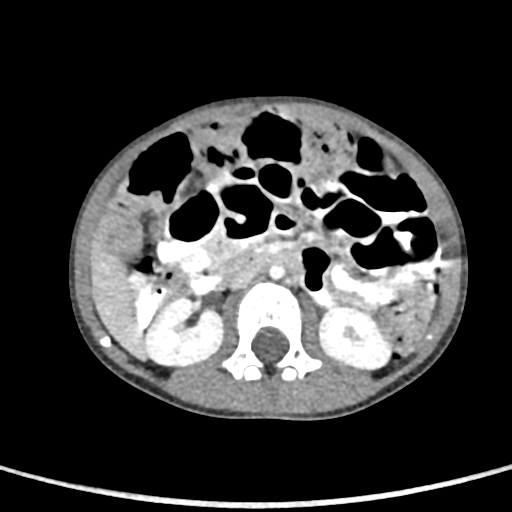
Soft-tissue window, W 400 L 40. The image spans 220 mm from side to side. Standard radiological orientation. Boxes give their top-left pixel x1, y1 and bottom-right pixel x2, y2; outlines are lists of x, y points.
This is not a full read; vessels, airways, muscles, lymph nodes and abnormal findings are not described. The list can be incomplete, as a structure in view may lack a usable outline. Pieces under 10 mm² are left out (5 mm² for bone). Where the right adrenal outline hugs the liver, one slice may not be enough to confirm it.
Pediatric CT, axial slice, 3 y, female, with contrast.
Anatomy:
Liver: outline [92, 239, 124, 265, 133, 312, 141, 330, 145, 361, 138, 359, 120, 345, 106, 329, 97, 313, 90, 280]. Large intestine: outline [266, 105, 289, 114, 341, 122, 378, 141, 391, 155, 393, 165, 385, 172, 367, 172, 349, 165, 341, 173, 321, 180, 311, 180, 292, 165, 270, 160, 239, 161, 207, 173, 190, 186, 162, 217, 155, 243, 157, 259, 163, 264, 178, 264, 188, 287, 183, 294, 161, 306, 144, 331, 136, 314, 126, 264, 92, 236, 106, 198, 138, 152, 159, 136, 184, 126, 244, 114]; outline [421, 280, 436, 281, 441, 286, 435, 309, 414, 350, 404, 360, 393, 363, 391, 358, 394, 349, 382, 333, 376, 321, 376, 315, 383, 307, 398, 302, 411, 284]. Right kidney: outline [182, 297, 187, 298, 193, 305, 193, 312, 185, 320, 184, 326, 188, 329, 194, 327, 205, 309, 214, 310, 223, 323, 222, 341, 212, 355, 198, 362, 181, 366, 161, 365, 148, 356, 145, 335, 161, 309]. The small intestine is at outline [249, 161, 288, 165, 310, 182, 335, 178, 350, 167, 367, 174, 384, 174, 398, 166, 404, 168, 419, 184, 437, 225, 442, 249, 441, 280, 413, 280, 396, 301, 383, 304, 373, 315, 343, 304, 321, 308, 299, 281, 298, 248, 324, 239, 319, 232, 307, 230, 292, 240, 263, 243, 234, 255, 225, 268, 227, 285, 224, 289, 203, 296, 193, 295, 189, 292, 189, 280, 182, 266, 177, 261, 163, 262, 158, 257, 157, 243, 164, 216, 181, 196, 208, 174]. Duodenum at outline [278, 252, 288, 252, 296, 257, 296, 265, 293, 270, 290, 270, 279, 264, 274, 264, 267, 271, 264, 272, 241, 270, 235, 273, 230, 273, 227, 271, 227, 268, 230, 263, 238, 256, 254, 253]. Spinal canal: outline [264, 327, 275, 327, 280, 329, 284, 333, 288, 341, 288, 348, 285, 355, 275, 363, 267, 363, 262, 361, 255, 355, 252, 350, 252, 340, 255, 334, 261, 328]. Left kidney: outline [337, 306, 364, 312, 373, 319, 392, 351, 385, 365, 372, 370, 361, 369, 323, 352, 318, 337, 319, 325, 323, 315]. Bones at outline [263, 283, 281, 286, 295, 299, 301, 322, 301, 345, 304, 351, 318, 362, 315, 369, 291, 379, 284, 377, 281, 362, 289, 349, 289, 341, 281, 330, 269, 325, 260, 328, 251, 341, 251, 349, 260, 365, 256, 378, 236, 377, 226, 367, 225, 363, 239, 341, 240, 305, 253, 287]. Skin surface: outline [236, 96, 309, 96, 360, 114, 408, 144, 433, 169, 451, 195, 459, 214, 467, 248, 467, 291, 461, 318, 451, 340, 433, 364, 416, 379, 354, 413, 315, 421, 286, 421, 226, 419, 187, 411, 141, 391, 113, 373, 92, 352, 76, 322, 68, 287, 68, 254, 76, 217, 96, 177, 127, 146, 179, 114, 207, 102].